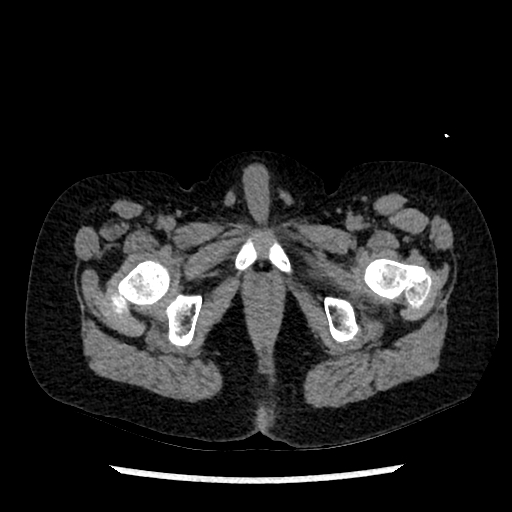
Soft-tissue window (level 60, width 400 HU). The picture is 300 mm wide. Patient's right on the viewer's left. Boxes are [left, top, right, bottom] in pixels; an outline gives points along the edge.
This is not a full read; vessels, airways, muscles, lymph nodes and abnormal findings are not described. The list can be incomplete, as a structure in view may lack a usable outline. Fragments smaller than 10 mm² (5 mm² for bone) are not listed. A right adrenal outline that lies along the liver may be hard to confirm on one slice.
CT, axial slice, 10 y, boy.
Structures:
Rectum: outline 261,302 269,303 274,308 274,320 272,327 268,334 264,336 261,336 256,332 251,319 252,307 255,304
Prostate: outline 262,280 270,282 273,285 274,294 272,297 266,299 257,298 252,293 253,285 256,282
Gonad (testis): [280, 190, 292, 204]
Right proximal femur: outline 146,261 156,262 163,266 167,271 169,283 166,291 157,300 148,304 127,301 126,305 128,310 118,311 112,299 112,296 116,295 119,291 118,285 135,267
Left proximal femur: outline 379,259 420,266 424,269 430,278 430,286 427,296 421,305 411,308 404,290 395,297 386,297 370,288 364,280 366,268 369,264
Other bones: outline 179,296 198,296 201,298 201,306 195,322 193,336 191,340 185,345 177,345 173,343 169,338 167,309 169,305; outline 248,242 250,242 253,246 255,251 255,258 250,264 241,269 236,265 236,258 243,246; outline 274,245 279,246 287,258 289,263 289,268 287,270 279,268 271,260 270,249; outline 327,298 343,300 350,305 357,326 356,332 350,339 338,341 332,336 324,306 324,301
Skin surface: outline 248,151 288,156 328,184 335,183 353,167 367,162 420,162 443,170 467,190 482,213 495,251 499,322 495,343 483,371 461,402 364,441 336,447 298,449 261,436 211,443 163,435 72,407 56,400 41,387 28,362 24,319 36,241 55,201 80,180 112,172 156,171 190,184 203,178 224,159